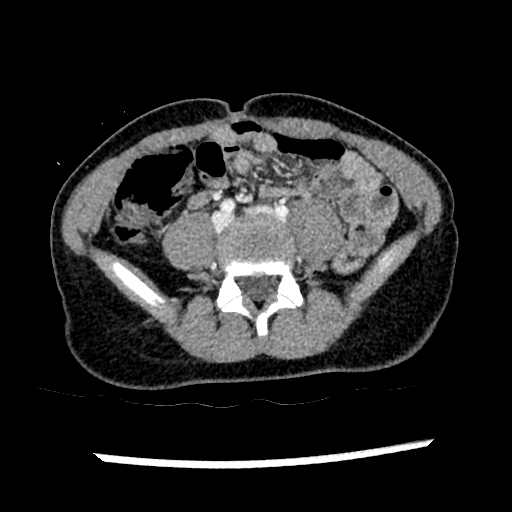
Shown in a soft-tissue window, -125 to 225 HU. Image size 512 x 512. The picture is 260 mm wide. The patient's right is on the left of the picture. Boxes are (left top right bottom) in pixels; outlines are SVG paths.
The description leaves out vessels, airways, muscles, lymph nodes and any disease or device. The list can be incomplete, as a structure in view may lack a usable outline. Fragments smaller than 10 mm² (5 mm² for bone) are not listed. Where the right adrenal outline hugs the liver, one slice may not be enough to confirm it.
Axial CT image, girl, 10 years old, contrast-enhanced.
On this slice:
Small intestine: outline M224 124L235 136L273 129L295 138L330 137L347 150L358 153L399 194L397 217L387 230L380 248L367 256L351 255L342 211L331 197L260 196L258 190L262 185L286 188L293 185L299 176L307 177L314 172L302 157L278 151H274L267 161L255 165L247 176L239 174L235 165L228 161L229 186L218 189L205 205L189 209L186 204L188 197L206 189L195 168L196 148Z
Large intestine: outline M175 143H188L194 149L192 172L195 183L171 214L149 226L143 243L121 244L112 231L115 221L113 199L120 180L137 157Z; (230 120 262 134); outline M346 243L348 245L349 257L351 259L355 257H360L365 261V263L361 268L356 271L348 274H338L334 272L332 269V262L336 252L340 247Z
Bones: outline M115 263L120 264L132 273L156 294L162 301L155 299V304H152L136 293L125 284L116 274L113 268V265Z; outline M233 261L252 264L280 261L287 265L291 276L298 286L302 298L301 304L293 308H278L271 313L266 318L267 332L264 335H259L256 326L257 319L259 315L278 300V287L283 276L280 273L271 274L264 271L235 275L232 279L239 288L242 297L241 304L248 314L245 315L233 311L224 312L218 306L217 299L220 288L228 274L226 267Z
Skin surface: outline M272 93L310 95L352 110L413 145L440 169L453 197L458 247L451 294L434 332L405 361L367 373H323L266 381L208 383L159 391L125 389L97 379L76 361L68 348L52 269L50 220L63 184L110 135L159 106L193 98L241 104Z